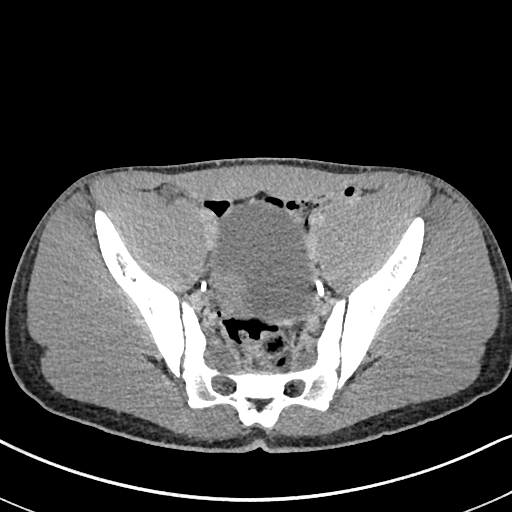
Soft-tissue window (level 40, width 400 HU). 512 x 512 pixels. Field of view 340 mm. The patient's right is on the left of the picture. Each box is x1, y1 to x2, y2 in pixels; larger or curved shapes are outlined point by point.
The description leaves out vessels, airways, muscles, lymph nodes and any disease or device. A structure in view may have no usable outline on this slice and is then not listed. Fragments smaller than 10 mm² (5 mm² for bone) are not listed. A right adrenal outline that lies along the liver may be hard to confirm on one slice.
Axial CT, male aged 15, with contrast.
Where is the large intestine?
At x1=177 y1=191 x2=192 y2=200; outline [210, 279, 237, 286, 242, 293, 243, 306, 251, 316, 265, 322, 281, 324, 285, 328, 288, 348, 272, 360, 268, 371, 258, 372, 244, 368, 230, 351, 210, 308, 208, 296]; outline [266, 196, 279, 196, 290, 199, 319, 199, 322, 203, 322, 210, 313, 220, 310, 235, 306, 235, 302, 231, 297, 220, 289, 211, 282, 207, 266, 203, 264, 201, 264, 198]; x1=341 y1=184 x2=360 y2=198.
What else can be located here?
Small intestine: x1=201 y1=198 x2=233 y2=219
Urinary bladder: outline [247, 204, 275, 206, 294, 218, 311, 267, 310, 283, 315, 305, 307, 317, 289, 322, 258, 317, 246, 308, 244, 292, 239, 285, 214, 278, 211, 248, 216, 225, 232, 209]
Rectum: x1=271 y1=352 x2=290 y2=371
Bones: outline [98, 210, 108, 217, 140, 268, 177, 297, 180, 318, 183, 302, 193, 309, 205, 338, 203, 361, 217, 372, 210, 379, 211, 387, 222, 396, 236, 391, 237, 384, 231, 375, 288, 374, 312, 367, 318, 359, 318, 340, 336, 302, 345, 301, 342, 330, 349, 295, 382, 267, 417, 217, 423, 221, 424, 233, 413, 273, 390, 303, 357, 367, 334, 390, 327, 408, 319, 410, 299, 403, 290, 404, 280, 411, 273, 425, 266, 427, 258, 422, 246, 425, 237, 409, 229, 403, 201, 408, 188, 404, 186, 381, 182, 375, 185, 354, 183, 352, 180, 356, 177, 376, 158, 349, 138, 307, 104, 261, 95, 226] with a hole [340, 361, 341, 374, 338, 379, 335, 369] with a hole [295, 378, 302, 379, 305, 388, 300, 396, 289, 398, 283, 394, 283, 386] with a hole [247, 396, 274, 399, 258, 413, 247, 409]
Skin surface: outline [225, 158, 305, 158, 361, 167, 406, 168, 435, 176, 458, 190, 482, 216, 510, 267, 510, 376, 470, 405, 429, 423, 365, 443, 304, 453, 199, 453, 166, 449, 99, 431, 41, 406, 20, 387, 12, 374, 2, 327, 18, 262, 44, 214, 69, 186, 93, 172, 124, 166, 186, 165]